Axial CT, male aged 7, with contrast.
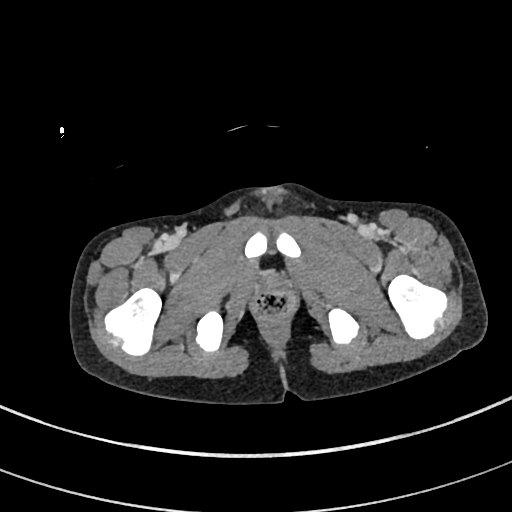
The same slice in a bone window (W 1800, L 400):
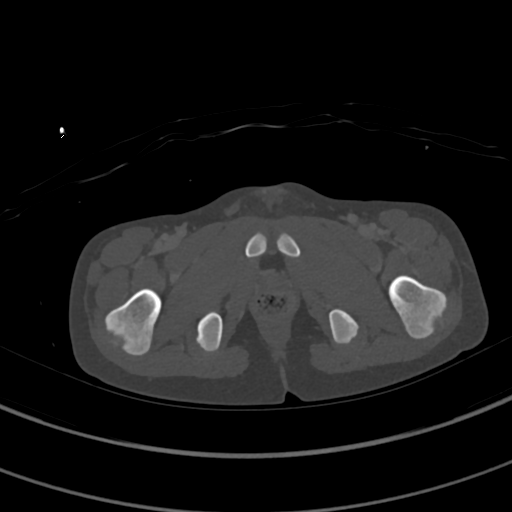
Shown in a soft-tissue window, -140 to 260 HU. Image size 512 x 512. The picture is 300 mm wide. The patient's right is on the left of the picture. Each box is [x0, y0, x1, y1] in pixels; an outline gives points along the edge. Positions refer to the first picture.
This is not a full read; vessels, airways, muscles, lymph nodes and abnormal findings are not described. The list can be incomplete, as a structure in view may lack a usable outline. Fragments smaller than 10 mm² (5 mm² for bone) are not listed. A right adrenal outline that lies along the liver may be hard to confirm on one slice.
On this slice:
The right proximal femur is at outline 145,288 153,290 159,296 161,308 153,325 148,350 142,354 134,355 122,348 123,339 117,345 111,342 110,340 113,335 105,328 105,317 110,311 123,304 136,292. Rectum at [252, 289, 296, 323]. Prostate at [267, 273, 282, 287]. Left proximal femur: [388, 275, 446, 338]. Other bones at [196, 311, 222, 351]; [245, 232, 266, 258]; [276, 233, 300, 257]; [328, 308, 358, 343]. Skin surface: outline 276,184 298,184 339,200 424,204 446,215 469,250 485,301 487,324 479,342 437,367 372,391 321,400 290,397 262,405 189,403 149,397 104,383 82,368 74,354 70,336 70,293 78,260 94,237 126,222 194,210 234,190.